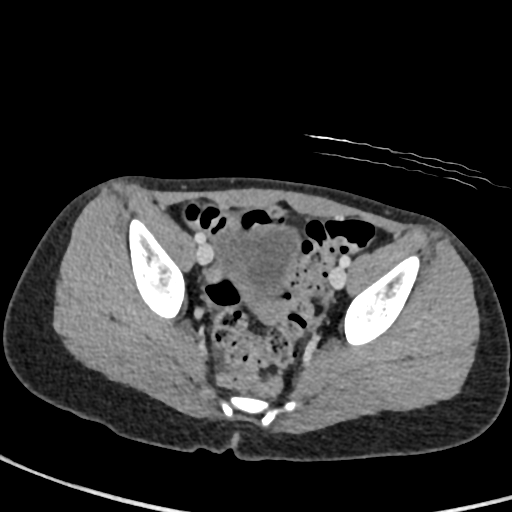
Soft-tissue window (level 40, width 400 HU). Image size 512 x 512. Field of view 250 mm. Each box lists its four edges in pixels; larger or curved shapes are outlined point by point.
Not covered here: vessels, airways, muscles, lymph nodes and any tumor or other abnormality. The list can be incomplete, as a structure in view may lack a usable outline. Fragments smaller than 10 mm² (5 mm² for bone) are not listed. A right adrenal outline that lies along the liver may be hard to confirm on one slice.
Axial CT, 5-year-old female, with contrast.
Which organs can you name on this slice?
Small intestine, large intestine, urinary bladder, rectum and uterus and cervix.
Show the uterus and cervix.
Outline (246, 293) (256, 299) (279, 300) (286, 305) (286, 311) (275, 324) (268, 325) (262, 322) (249, 308) (243, 297).
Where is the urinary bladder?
Outline (263, 227) (291, 228) (297, 233) (298, 244) (296, 257) (280, 287) (271, 295) (256, 297) (244, 281) (236, 248) (242, 234).
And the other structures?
- Small intestine: left=182, top=200, right=287, bottom=237; left=203, top=267, right=241, bottom=307
- Large intestine: outline (313, 218) (362, 219) (375, 227) (375, 234) (362, 250) (335, 258) (327, 273) (326, 285) (315, 298) (313, 315) (296, 345) (297, 355) (288, 366) (271, 364) (254, 371) (229, 364) (224, 350) (212, 339) (214, 319) (224, 310) (241, 310) (248, 329) (262, 338) (285, 316) (288, 305) (278, 293) (296, 263) (306, 223)
- Rectum: outline (219, 364) (254, 373) (262, 380) (279, 376) (283, 383) (282, 388) (273, 397) (263, 398) (250, 391) (221, 387) (217, 384) (216, 381) (217, 367)
- Bones: outline (134, 220) (143, 224) (179, 269) (183, 278) (183, 298) (179, 309) (172, 317) (163, 317) (156, 313) (146, 303) (136, 284) (130, 250) (130, 225); left=223, top=405, right=231, bottom=414; left=232, top=398, right=266, bottom=411; left=263, top=412, right=274, bottom=424; outline (410, 257) (417, 259) (418, 268) (409, 293) (395, 319) (373, 339) (358, 345) (351, 343) (346, 337) (344, 321) (353, 300)
- Skin surface: outline (122, 176) (254, 177) (300, 182) (350, 192) (439, 222) (481, 264) (510, 327) (510, 398) (487, 429) (456, 447) (419, 455) (323, 463) (250, 461) (220, 453) (156, 447) (122, 437) (39, 399) (18, 380) (1, 354) (1, 316) (30, 256) (58, 214) (86, 190)